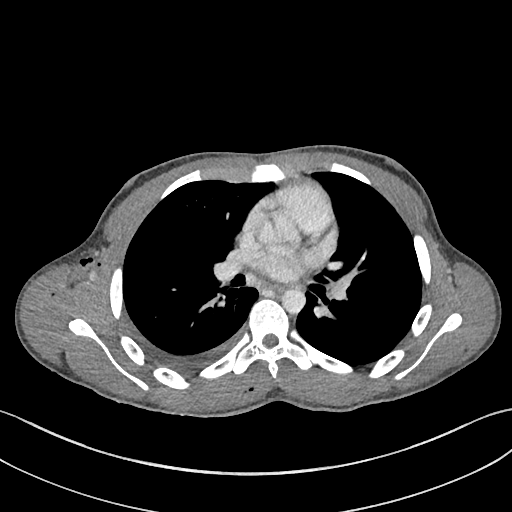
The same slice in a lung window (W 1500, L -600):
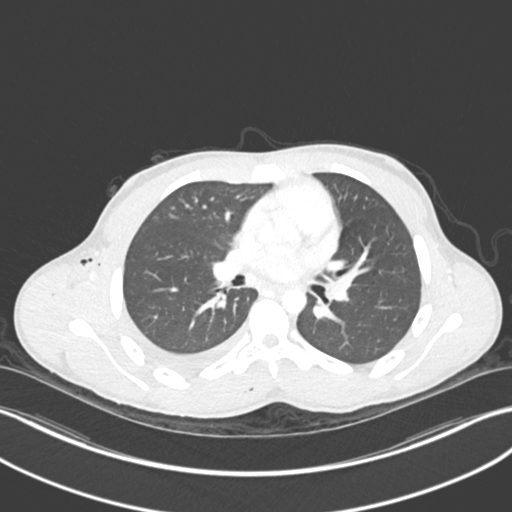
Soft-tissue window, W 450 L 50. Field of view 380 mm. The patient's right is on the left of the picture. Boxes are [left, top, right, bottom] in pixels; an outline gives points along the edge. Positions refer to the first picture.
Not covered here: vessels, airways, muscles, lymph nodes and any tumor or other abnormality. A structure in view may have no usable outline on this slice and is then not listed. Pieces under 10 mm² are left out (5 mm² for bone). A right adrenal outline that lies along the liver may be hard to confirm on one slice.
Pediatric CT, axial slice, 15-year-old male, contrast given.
Outlined structures:
| Organ or tissue | Where |
|---|---|
| Right lung | outline 204,180 272,184 272,188 248,210 224,259 216,261 212,267 218,288 254,288 257,298 242,324 224,341 196,353 173,353 154,344 128,313 122,289 124,260 146,217 181,186 with a hole 218,291 226,294 226,305 207,308 198,314 199,307; [232, 275, 244, 285]; 92.2 cm² |
| Heart | outline 300,181 316,184 327,197 336,226 336,245 326,262 304,279 275,281 244,262 240,250 242,232 256,204 272,192; 41.4 cm² |
| Esophagus | [261, 281, 284, 294] |
| Spinal canal | [263, 334, 277, 347] |
| Left lung | outline 316,172 344,174 370,186 391,205 413,241 421,275 419,308 407,332 393,348 367,363 352,365 333,357 311,345 296,328 298,315 306,305 306,295 313,293 310,286 320,284 329,301 347,300 346,291 353,279 364,271 358,268 368,253 366,248 354,266 335,279 323,273 341,269 344,262 332,257 338,247 340,226 329,193 313,176 with a hole 316,295 328,305 337,318 335,320 317,318 313,314; [316, 275, 326, 283]; 79.3 cm² |
| Bones | outline 77,318 82,319 93,330 101,342 107,348 115,362 127,373 142,381 147,386 147,389 143,389 133,380 123,374 112,363 103,348 93,338 89,336 77,335 69,328 69,323; [109, 269, 122, 318]; outline 123,336 130,338 137,344 142,351 143,363 141,365 137,364 126,353 121,344 121,339; outline 160,367 165,367 173,370 188,385 182,389 178,389 162,383 154,375 154,371; outline 196,170 199,171 200,179 188,181 176,187 162,197 162,194 172,183 179,178; outline 262,300 271,300 284,311 288,324 286,338 290,343 306,350 304,345 291,335 294,331 304,342 346,364 351,371 338,373 313,362 307,369 302,369 292,359 281,357 275,361 277,366 275,377 270,372 269,362 260,358 251,362 239,374 230,370 214,378 201,375 204,369 228,353 245,334 249,340 236,352 236,358 252,341 250,314 254,306 with a hole 267,333 275,334 279,340 279,343 270,349 262,344 262,338; [252, 164, 284, 181]; outline 334,163 358,171 369,180 369,183 340,171 333,171 331,167; outline 395,350 401,350 403,352 403,356 398,363 383,375 378,377 371,377 370,374 377,362; outline 453,313 457,313 460,315 461,323 455,329 445,331 442,333 433,342 419,363 405,375 399,379 396,379 396,375 412,366 418,360 424,352 426,346 439,331 445,321; [412, 305, 431, 335]; [414, 236, 430, 282] |
| Skin surface | outline 316,145 357,148 386,156 400,164 424,190 446,239 489,276 499,297 499,326 490,345 472,362 412,395 347,411 318,411 285,401 273,401 234,415 198,417 153,411 105,397 52,371 23,345 16,328 15,312 24,285 42,267 80,245 92,232 113,197 132,177 189,154 263,154 |